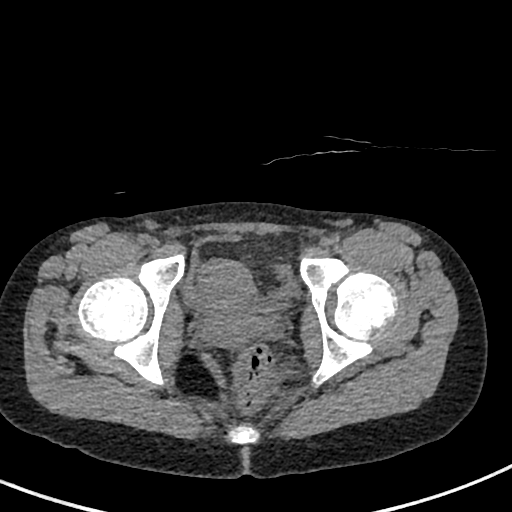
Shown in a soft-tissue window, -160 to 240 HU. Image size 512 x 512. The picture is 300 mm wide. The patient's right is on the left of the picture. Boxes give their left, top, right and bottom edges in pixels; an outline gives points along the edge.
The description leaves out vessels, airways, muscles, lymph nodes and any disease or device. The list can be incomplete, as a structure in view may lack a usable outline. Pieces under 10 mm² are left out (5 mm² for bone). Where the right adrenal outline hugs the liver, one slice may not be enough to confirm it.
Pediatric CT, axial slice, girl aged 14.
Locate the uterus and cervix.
At left=197, top=258, right=253, bottom=298; left=198, top=315, right=278, bottom=347.
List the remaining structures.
- Urinary bladder: outline (224, 234) (238, 234) (242, 239) (240, 241) (207, 240) (199, 245) (197, 249) (198, 264) (193, 279) (194, 290) (204, 300) (213, 304) (226, 306) (238, 305) (255, 297) (265, 297) (271, 302) (271, 306) (268, 310) (235, 315) (211, 315) (196, 311) (187, 306) (183, 301) (182, 287) (188, 273) (190, 253) (194, 242) (203, 236)
- Rectum: outline (254, 344) (264, 344) (271, 350) (275, 358) (275, 379) (259, 409) (252, 415) (245, 415) (239, 410) (234, 400) (231, 375) (232, 363) (238, 351)
- Right femoral head: outline (119, 276) (130, 279) (141, 289) (147, 301) (147, 318) (142, 328) (128, 339) (116, 342) (103, 341) (90, 335) (81, 327) (77, 309) (80, 300) (92, 285) (98, 281)
- Left femoral head: outline (358, 273) (377, 275) (389, 283) (395, 291) (397, 302) (395, 317) (390, 326) (374, 339) (352, 337) (343, 332) (334, 322) (338, 299) (337, 288) (346, 278)
- Other bones: outline (175, 255) (183, 257) (183, 273) (169, 292) (161, 319) (157, 340) (157, 362) (162, 382) (154, 383) (146, 379) (129, 362) (118, 357) (114, 350) (118, 346) (144, 335) (152, 325) (154, 305) (150, 293) (138, 277) (142, 266) (153, 260); left=231, top=428, right=256, bottom=443; outline (304, 258) (333, 258) (340, 260) (347, 268) (347, 273) (333, 282) (326, 291) (323, 307) (325, 320) (337, 334) (353, 341) (358, 339) (371, 348) (367, 354) (319, 383) (314, 380) (314, 375) (319, 369) (323, 357) (322, 328) (312, 302) (312, 293) (300, 272) (300, 265)
- Skin surface: outline (230, 201) (382, 214) (416, 222) (443, 238) (460, 256) (475, 282) (487, 331) (483, 386) (464, 419) (438, 440) (382, 461) (266, 479) (205, 479) (101, 461) (30, 435) (1, 417) (1, 287) (38, 242) (56, 230) (90, 218) (130, 216)